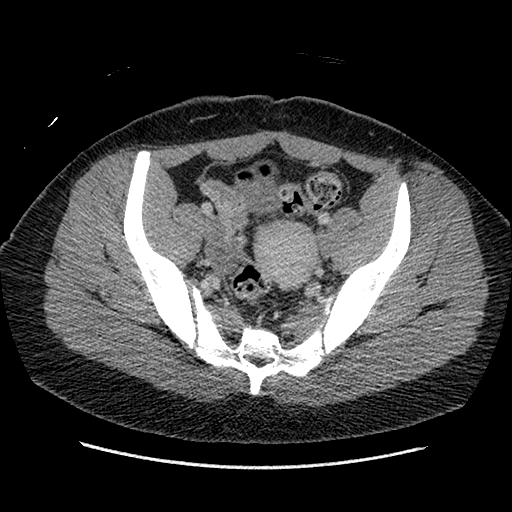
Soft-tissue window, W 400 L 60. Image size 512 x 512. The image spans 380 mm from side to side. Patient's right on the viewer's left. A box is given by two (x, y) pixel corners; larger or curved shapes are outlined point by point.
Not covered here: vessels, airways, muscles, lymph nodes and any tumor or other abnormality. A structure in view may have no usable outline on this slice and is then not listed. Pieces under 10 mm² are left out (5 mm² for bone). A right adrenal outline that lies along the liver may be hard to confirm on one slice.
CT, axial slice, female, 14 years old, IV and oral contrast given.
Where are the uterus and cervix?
Outline (267, 222) (300, 222) (307, 225) (315, 237) (317, 245) (315, 268) (312, 274) (295, 288) (285, 288) (267, 282) (256, 267) (253, 253) (254, 235) (257, 227).
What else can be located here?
Small intestine: outline (207, 180) (225, 183) (238, 192) (241, 197) (247, 255) (242, 262) (227, 271) (224, 268) (223, 257) (218, 244) (218, 230) (214, 219) (216, 207) (211, 201) (200, 196) (198, 190) (199, 185)
Large intestine: (230, 260)-(270, 302); outline (260, 159) (270, 161) (279, 170) (286, 183) (300, 181) (322, 170) (333, 172) (341, 178) (341, 197) (332, 207) (320, 213) (285, 213) (282, 211) (281, 193) (276, 187) (266, 184) (238, 184) (235, 182) (237, 170)
Urinary bladder: (244, 185)-(279, 213)
Skeleton: outline (141, 151) (149, 152) (150, 160) (141, 213) (147, 242) (182, 274) (193, 322) (198, 323) (193, 286) (199, 291) (202, 304) (221, 339) (234, 350) (239, 346) (245, 328) (275, 335) (286, 350) (300, 345) (316, 331) (322, 333) (330, 315) (326, 308) (329, 305) (332, 309) (345, 281) (385, 249) (393, 227) (398, 190) (403, 183) (410, 205) (408, 247) (371, 307) (373, 313) (370, 312) (344, 341) (329, 353) (324, 351) (319, 362) (304, 375) (293, 375) (282, 369) (267, 375) (258, 392) (253, 394) (246, 372) (232, 366) (217, 366) (200, 357) (196, 351) (199, 335) (195, 334) (194, 345) (190, 347) (162, 319) (151, 299) (141, 271) (129, 251) (123, 229) (129, 185) with a hole (254, 351) (263, 352) (274, 361) (257, 368) (242, 357)
Outer skin contour: outline (205, 94) (261, 94) (280, 98) (308, 96) (376, 118) (407, 134) (448, 162) (507, 219) (511, 240) (509, 297) (487, 363) (459, 407) (415, 425) (349, 439) (279, 445) (201, 443) (144, 433) (105, 421) (68, 404) (34, 381) (18, 349) (1, 293) (1, 242) (46, 185) (86, 148) (145, 114)